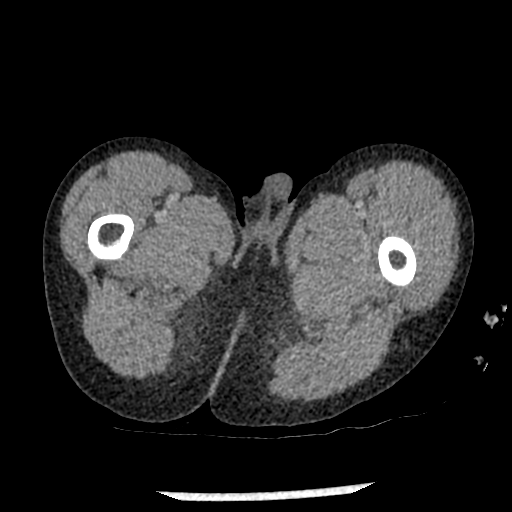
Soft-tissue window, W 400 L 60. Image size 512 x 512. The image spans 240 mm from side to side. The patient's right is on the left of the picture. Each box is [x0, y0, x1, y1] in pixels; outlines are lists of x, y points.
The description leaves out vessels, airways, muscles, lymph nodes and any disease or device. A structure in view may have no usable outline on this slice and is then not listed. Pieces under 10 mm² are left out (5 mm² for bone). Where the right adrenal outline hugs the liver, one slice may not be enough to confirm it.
Transverse CT slice, male, 5 years old, contrast-enhanced.
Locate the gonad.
At [269, 174, 291, 199].
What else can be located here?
- Bone: [87, 214, 134, 259]; [378, 236, 416, 285]
- Body surface (skin): outline 134,136 156,138 179,147 238,194 252,191 265,175 276,171 288,173 296,182 309,180 344,155 373,144 402,143 432,153 459,180 469,202 474,233 467,278 441,335 426,355 386,390 333,418 310,425 247,428 229,425 206,412 196,412 172,422 147,423 123,417 100,405 71,378 56,346 44,289 44,226 54,194 72,166 101,144